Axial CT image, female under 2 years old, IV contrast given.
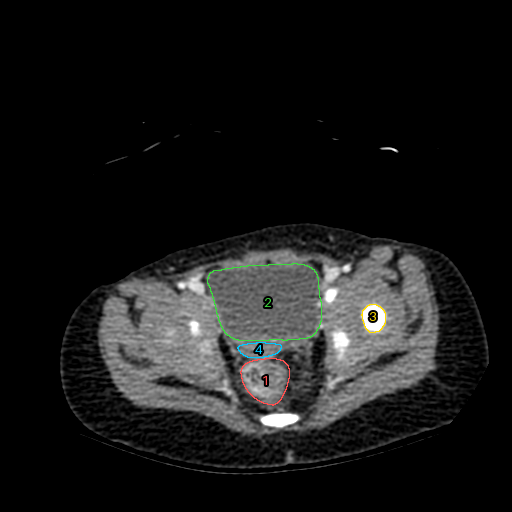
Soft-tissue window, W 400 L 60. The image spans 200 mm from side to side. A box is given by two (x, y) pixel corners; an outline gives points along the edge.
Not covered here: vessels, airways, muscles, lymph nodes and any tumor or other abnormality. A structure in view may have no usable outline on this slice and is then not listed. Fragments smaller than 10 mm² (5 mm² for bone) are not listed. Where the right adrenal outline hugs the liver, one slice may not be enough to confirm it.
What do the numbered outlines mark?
1: rectum
2: bladder
3: head of the left femur
4: large bowel
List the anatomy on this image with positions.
[{"structure": "large bowel", "location": ["(237, 342)-(281, 357)"]},
{"structure": "bladder", "location": ["outline (292, 263) (307, 265) (317, 274) (321, 321) (316, 332) (307, 338) (287, 340) (238, 340) (227, 335) (218, 320) (207, 283) (209, 273) (247, 265)"], "area": "area 11.8 cm²"},
{"structure": "rectum", "location": ["(240, 358)-(289, 405)"], "area": "area 2.8 cm²"},
{"structure": "head of the right femur", "location": ["(165, 328)-(175, 338)"]},
{"structure": "head of the left femur", "location": ["(361, 304)-(385, 332)"]},
{"structure": "remaining bones", "location": ["(261, 414)-(298, 427)", "(333, 331)-(349, 357)"]},
{"structure": "body surface (skin)", "location": ["outline (291, 222) (314, 222) (372, 236) (417, 242) (442, 251) (459, 268) (479, 307) (489, 345) (489, 358) (473, 391) (446, 425) (346, 463) (280, 473) (234, 475) (184, 469) (116, 449) (103, 443) (74, 416) (62, 391) (59, 350) (70, 315) (91, 290) (174, 250)"]}]